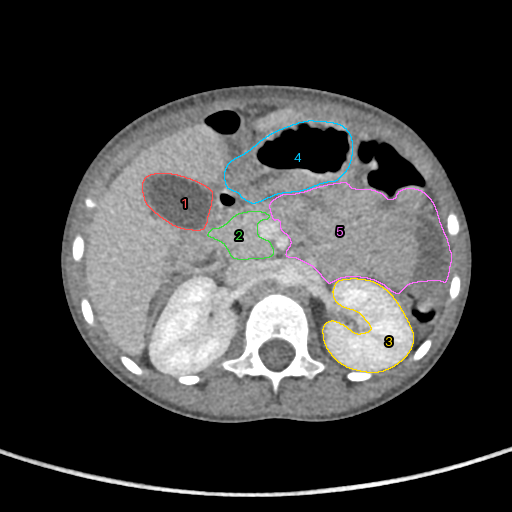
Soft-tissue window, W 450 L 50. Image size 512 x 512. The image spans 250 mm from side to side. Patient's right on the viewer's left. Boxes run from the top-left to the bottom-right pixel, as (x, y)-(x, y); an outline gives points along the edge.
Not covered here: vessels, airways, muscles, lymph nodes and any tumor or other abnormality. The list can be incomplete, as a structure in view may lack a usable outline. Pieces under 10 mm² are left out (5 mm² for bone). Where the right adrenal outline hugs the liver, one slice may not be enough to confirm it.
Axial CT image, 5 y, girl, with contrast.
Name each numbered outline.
1: gallbladder
2: pancreas
3: left kidney
4: stomach
5: small intestine
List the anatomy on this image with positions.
| Organ or tissue | Where |
|---|---|
| Spinal canal | outline (271, 340) (281, 340) (288, 344) (291, 349) (291, 358) (289, 363) (285, 367) (278, 370) (268, 368) (264, 364) (259, 355) (259, 351) (262, 346) |
| Liver | outline (200, 125) (214, 132) (227, 149) (225, 164) (215, 182) (155, 170) (146, 174) (140, 183) (141, 198) (146, 208) (174, 228) (180, 239) (147, 306) (143, 351) (139, 355) (131, 355) (108, 335) (90, 296) (86, 256) (92, 220) (107, 190) (136, 158) (165, 138); outline (281, 109) (292, 109) (302, 113) (304, 116) (300, 119) (268, 130) (261, 131) (255, 127) (254, 123) (256, 121); 35.3 cm² |
| Gallbladder | outline (154, 173) (171, 173) (184, 176) (205, 185) (212, 191) (211, 206) (203, 229) (184, 229) (172, 225) (146, 204) (142, 192) (142, 182) (146, 176); 7.4 cm² |
| Stomach | outline (308, 120) (340, 124) (351, 136) (351, 160) (337, 180) (300, 191) (278, 193) (255, 203) (227, 188) (224, 171) (231, 160) (269, 134); 17.2 cm² |
| Pancreas | outline (247, 211) (261, 211) (269, 215) (267, 219) (263, 219) (257, 224) (257, 233) (260, 237) (270, 242) (273, 248) (273, 254) (271, 256) (248, 259) (233, 258) (223, 243) (207, 235) (212, 228) (218, 228) (236, 214); 4.9 cm² |
| Duodenum | outline (205, 239) (215, 241) (224, 248) (226, 259) (223, 266) (215, 271) (207, 273) (180, 273) (176, 269) (176, 258) (180, 251) (188, 244); outline (218, 190) (226, 190) (236, 195) (240, 199) (240, 206) (239, 209) (225, 222) (218, 225) (211, 225) (209, 223) (209, 217) (212, 210) (214, 196); 5.3 cm² |
| Small intestine | outline (340, 182) (356, 189) (375, 190) (388, 199) (405, 188) (424, 192) (435, 206) (451, 252) (446, 281) (413, 282) (399, 293) (373, 279) (359, 276) (341, 277) (328, 283) (311, 265) (286, 256) (291, 242) (281, 230) (280, 222) (272, 218) (270, 202) (282, 194); 34.3 cm² |
| Large intestine | outline (172, 270) (174, 270) (178, 274) (179, 281) (166, 301) (161, 305) (154, 306) (153, 299) (156, 289) (162, 278); outline (369, 137) (386, 140) (402, 152) (421, 171) (426, 180) (425, 186) (423, 188) (401, 187) (392, 197) (389, 197) (373, 187) (352, 185) (350, 179) (356, 148) (360, 140); outline (424, 282) (438, 282) (442, 284) (445, 290) (445, 302) (435, 325) (425, 336) (420, 337) (416, 333) (410, 318) (400, 301) (400, 296) (410, 285); 12.7 cm² |
| Right kidney | outline (201, 276) (211, 278) (216, 284) (213, 303) (235, 314) (235, 334) (223, 354) (205, 369) (186, 375) (164, 373) (150, 359) (150, 338) (175, 291) (188, 280); 14.4 cm² |
| Left kidney | outline (350, 278) (370, 280) (386, 289) (400, 306) (413, 332) (413, 343) (407, 355) (383, 371) (366, 372) (346, 367) (331, 355) (324, 343) (322, 329) (331, 320) (358, 334) (371, 328) (358, 312) (341, 306) (333, 297) (335, 283); 14.0 cm² |
| Bones | (72, 236)-(83, 260); (81, 300)-(93, 323); (121, 357)-(141, 374); (179, 375)-(199, 384); outline (272, 294) (288, 297) (301, 307) (307, 322) (307, 352) (314, 361) (324, 367) (311, 377) (285, 375) (279, 380) (275, 389) (272, 380) (266, 375) (244, 373) (240, 376) (222, 364) (242, 355) (246, 345) (246, 325) (250, 314) (258, 302) with a hole (274, 336) (289, 341) (296, 351) (292, 362) (281, 372) (268, 370) (257, 352) (264, 341); (348, 372)-(370, 381); (414, 340)-(430, 359); (447, 214)-(458, 234); (449, 276)-(460, 298) |
| Skin surface | outline (250, 85) (325, 90) (361, 100) (391, 114) (410, 127) (430, 148) (446, 172) (463, 209) (470, 239) (471, 272) (457, 327) (437, 361) (416, 383) (363, 413) (326, 421) (262, 419) (240, 422) (206, 421) (175, 413) (141, 396) (111, 373) (91, 351) (71, 315) (62, 280) (62, 238) (72, 198) (94, 157) (126, 125) (163, 104) (209, 90) |